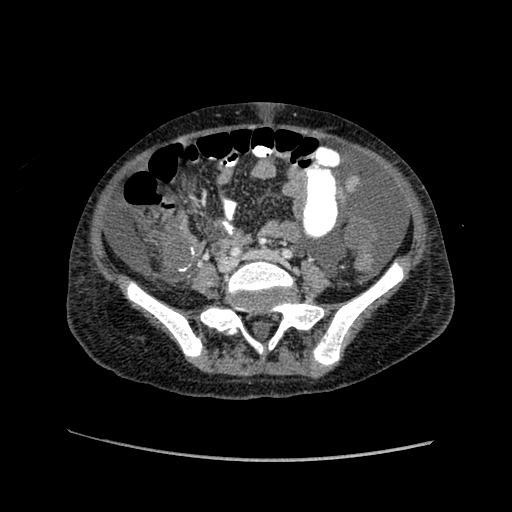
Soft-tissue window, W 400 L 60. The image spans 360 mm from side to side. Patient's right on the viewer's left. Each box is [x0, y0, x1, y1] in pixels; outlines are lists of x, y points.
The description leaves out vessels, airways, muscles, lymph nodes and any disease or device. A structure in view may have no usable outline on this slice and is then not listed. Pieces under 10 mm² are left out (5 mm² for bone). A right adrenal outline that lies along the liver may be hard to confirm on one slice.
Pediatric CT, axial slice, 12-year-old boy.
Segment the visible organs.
Small bowel at outline 250,127 281,127 305,132 339,152 339,174 355,176 358,183 349,193 337,221 322,237 305,235 287,240 262,236 248,246 232,247 224,257 216,259 210,250 215,236 212,223 222,215 224,196 235,202 235,226 251,234 271,220 279,222 295,218 294,200 280,192 287,179 288,166 278,162 274,176 255,178 252,169 258,157 245,154 237,161 230,181 222,186 215,182 219,166 213,161 188,164 181,169 171,187 185,211 188,229 203,248 190,270 184,273 168,270 154,240 141,229 124,201 123,180 152,152 166,144; area 85.0 cm². Large bowel at [344, 216, 376, 271]; area 6.3 cm². Bone: outline 131,283 135,284 156,301 185,318 191,331 201,343 200,353 197,356 187,355 174,335 157,317 130,299 127,289; outline 210,308 216,308 220,310 225,309 232,311 241,321 243,329 247,334 263,347 262,351 260,353 245,337 242,330 238,326 235,328 235,331 233,333 230,333 229,328 219,330 205,323 200,318 200,316 203,312; [228, 261, 292, 291]; outline 304,303 321,308 323,310 323,315 308,329 298,329 292,325 287,327 282,332 273,348 270,349 268,347 270,340 275,335 283,319 283,314 280,311 275,311 274,308 282,304 291,305; outline 395,263 402,270 402,278 372,301 355,318 344,334 341,342 338,344 340,347 337,360 330,364 319,362 314,356 314,350 322,341 325,341 324,336 327,335 328,329 338,310 370,289. Body surface (skin): outline 242,102 278,102 336,114 376,136 412,169 433,204 453,281 453,311 446,327 436,338 390,367 339,389 251,399 174,393 121,377 99,365 86,353 68,325 66,298 72,242 92,191 130,147 162,124 200,108.